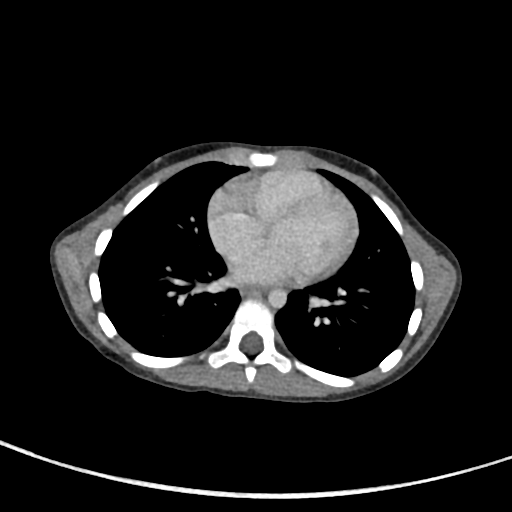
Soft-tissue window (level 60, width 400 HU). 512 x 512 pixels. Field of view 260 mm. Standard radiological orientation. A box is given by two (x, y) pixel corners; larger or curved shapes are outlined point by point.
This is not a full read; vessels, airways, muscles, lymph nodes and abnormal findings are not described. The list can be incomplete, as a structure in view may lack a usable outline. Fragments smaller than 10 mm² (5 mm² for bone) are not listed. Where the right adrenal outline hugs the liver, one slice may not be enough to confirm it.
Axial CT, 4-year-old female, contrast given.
Structures:
| Label | Position |
|---|---|
| Spinal canal | (240, 335)-(260, 354) |
| Right lung | outline (205, 162) (220, 162) (241, 169) (211, 192) (205, 207) (207, 235) (225, 270) (214, 277) (207, 269) (207, 281) (196, 278) (190, 281) (167, 274) (155, 281) (187, 288) (182, 291) (169, 289) (164, 294) (166, 298) (173, 298) (179, 308) (190, 296) (224, 294) (229, 290) (237, 292) (239, 301) (222, 331) (206, 347) (185, 355) (151, 355) (123, 337) (108, 316) (100, 285) (100, 263) (114, 231) (133, 210) (174, 176) |
| Left lung | outline (328, 173) (358, 188) (387, 219) (405, 249) (413, 283) (413, 307) (401, 340) (376, 365) (354, 375) (338, 375) (305, 363) (288, 348) (276, 326) (276, 315) (286, 306) (293, 292) (308, 291) (316, 286) (321, 288) (343, 270) (356, 249) (360, 237) (358, 213) (350, 198) (327, 177) with a hole (338, 281) (344, 282) (342, 286) (348, 292) (350, 303) (327, 308) (332, 324) (315, 328) (311, 322) (318, 312) (313, 310) (307, 314) (307, 292) (310, 290) (330, 299) (335, 294) with a hole (357, 287) (368, 287) (370, 292) (357, 294) |
| Heart | outline (279, 167) (309, 170) (323, 176) (344, 194) (357, 219) (358, 234) (345, 261) (328, 277) (300, 288) (257, 286) (236, 280) (215, 248) (208, 229) (208, 204) (218, 188) (239, 174) |
| Esophagus | (242, 287)-(268, 299) |
| Right nipple region | (153, 158)-(161, 166) |
| Left nipple region | (369, 168)-(377, 176) |
| Bones | (89, 273)-(100, 301); (95, 229)-(111, 255); (98, 313)-(115, 337); outline (153, 183) (157, 183) (155, 187) (130, 211) (124, 213) (124, 209) (131, 199) (144, 188); outline (133, 353) (139, 353) (161, 358) (180, 358) (181, 360) (175, 365) (169, 367) (155, 368) (141, 364) (136, 361) (132, 356); outline (248, 301) (262, 305) (271, 315) (273, 346) (279, 354) (289, 361) (290, 368) (288, 371) (282, 372) (271, 363) (255, 363) (256, 357) (264, 349) (264, 344) (263, 338) (252, 329) (241, 337) (238, 344) (238, 349) (247, 359) (245, 363) (229, 361) (218, 367) (213, 367) (210, 364) (209, 357) (227, 347) (236, 313); (245, 367)-(255, 381); (250, 153)-(275, 165); outline (296, 362) (327, 374) (346, 378) (351, 380) (352, 384) (349, 386) (342, 387) (326, 384) (313, 378) (297, 367); outline (374, 196) (384, 202) (395, 214) (402, 229) (401, 233) (394, 227) (376, 203) (373, 197); (380, 349)-(401, 371); (408, 309)-(421, 334); (411, 262)-(423, 289) |
| Skin surface | outline (211, 142) (311, 146) (355, 159) (377, 172) (414, 216) (450, 250) (461, 276) (457, 300) (438, 337) (416, 365) (393, 382) (349, 399) (273, 401) (185, 391) (148, 381) (104, 356) (82, 336) (68, 316) (54, 282) (50, 253) (55, 239) (155, 159) (180, 148) |